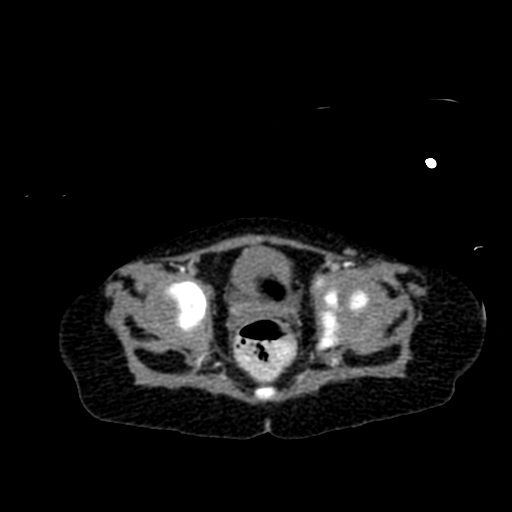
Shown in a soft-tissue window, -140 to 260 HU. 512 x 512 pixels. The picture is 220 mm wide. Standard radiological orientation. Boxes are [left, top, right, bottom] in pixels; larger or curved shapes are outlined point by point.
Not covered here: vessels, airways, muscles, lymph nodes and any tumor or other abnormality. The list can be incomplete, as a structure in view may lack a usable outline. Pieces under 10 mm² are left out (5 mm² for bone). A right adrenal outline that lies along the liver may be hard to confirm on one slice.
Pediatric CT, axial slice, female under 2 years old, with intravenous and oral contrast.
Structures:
[{"structure": "uterus with cervix", "location": ["[226, 289, 303, 316]"]},
{"structure": "bladder", "location": ["[229, 244, 291, 295]"]},
{"structure": "rectum", "location": ["outline 261,317 275,317 288,323 297,339 297,352 292,363 269,384 258,383 246,375 232,354 232,337 236,328"]},
{"structure": "large bowel", "location": ["[258, 276, 289, 301]"]},
{"structure": "head of the left femur", "location": ["[347, 289, 369, 311]"]},
{"structure": "remaining bones", "location": ["[168, 281, 206, 329]", "[256, 388, 273, 397]", "[321, 312, 336, 347]", "[325, 292, 336, 306]"]},
{"structure": "body surface (skin)", "location": ["outline 243,217 284,218 320,226 404,260 442,268 462,280 482,307 485,336 479,355 448,398 416,413 293,439 202,437 113,423 93,415 80,399 60,354 58,333 68,306 141,252 191,230"]}]